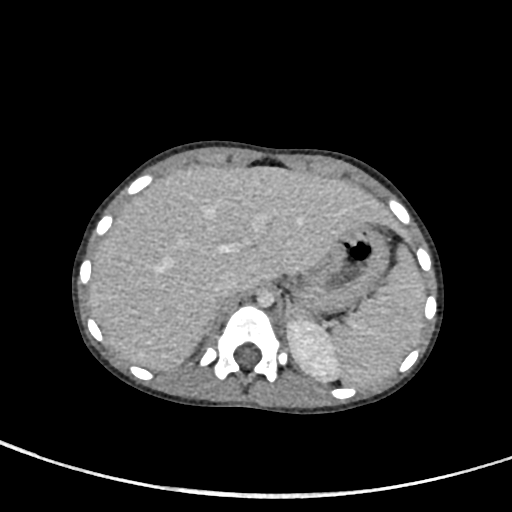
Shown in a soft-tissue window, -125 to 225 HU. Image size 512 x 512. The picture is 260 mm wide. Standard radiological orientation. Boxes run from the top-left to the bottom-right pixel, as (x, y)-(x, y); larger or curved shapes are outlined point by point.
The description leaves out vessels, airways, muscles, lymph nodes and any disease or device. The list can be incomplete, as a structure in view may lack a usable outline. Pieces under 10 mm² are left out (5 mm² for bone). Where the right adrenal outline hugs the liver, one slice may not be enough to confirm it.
Pediatric CT, axial slice, 4-year-old girl, with contrast.
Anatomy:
The spinal canal is at outline (246, 344) (254, 346) (258, 351) (258, 357) (256, 362) (253, 366) (249, 368) (241, 366) (235, 358) (236, 350) (239, 347). The liver is at outline (258, 166) (280, 167) (357, 184) (394, 215) (408, 238) (380, 224) (367, 223) (346, 229) (318, 258) (299, 270) (280, 273) (245, 291) (227, 283) (217, 284) (212, 291) (211, 313) (197, 345) (180, 363) (168, 368) (153, 368) (119, 355) (102, 333) (90, 306) (94, 254) (118, 211) (156, 180) (182, 168). Spleen: outline (401, 244) (415, 262) (425, 288) (419, 335) (387, 377) (366, 387) (349, 387) (341, 380) (342, 365) (332, 329) (343, 324) (361, 303) (373, 298) (386, 284). Stomach: outline (361, 226) (376, 230) (389, 250) (387, 268) (379, 284) (347, 309) (319, 318) (295, 315) (292, 294) (276, 279) (307, 268) (321, 258) (342, 234). Large intestine: (381, 228)-(392, 237). Right adrenal gland: (203, 317)-(215, 336). Left adrenal gland: (286, 295)-(290, 320). Left kidney at outline (293, 316) (312, 320) (325, 331) (331, 340) (339, 364) (339, 374) (335, 379) (327, 382) (318, 381) (310, 376) (295, 361) (290, 350) (286, 332) (287, 323). Skeleton at (80, 261)-(90, 282); (88, 320)-(101, 340); (97, 216)-(111, 234); (128, 176)-(151, 193); (131, 366)-(151, 379); (201, 348)-(216, 365); outline (246, 306) (254, 307) (267, 317) (278, 343) (275, 353) (275, 378) (272, 381) (264, 373) (254, 370) (262, 358) (262, 352) (250, 340) (239, 344) (233, 351) (232, 355) (238, 365) (238, 369) (230, 371) (221, 379) (216, 375) (215, 367) (220, 359) (218, 341) (224, 333) (230, 318) (238, 310); (278, 353)-(286, 363); (332, 388)-(354, 398); (390, 201)-(409, 223); (400, 351)-(417, 371); (417, 249)-(430, 270); (425, 296)-(435, 318). The outer skin contour is at outline (207, 140) (275, 148) (312, 148) (345, 154) (377, 170) (407, 199) (431, 236) (439, 257) (443, 313) (429, 355) (404, 385) (372, 403) (329, 413) (282, 413) (246, 407) (189, 405) (156, 397) (129, 385) (91, 353) (78, 328) (72, 301) (74, 260) (88, 222) (103, 200) (141, 164) (175, 146).